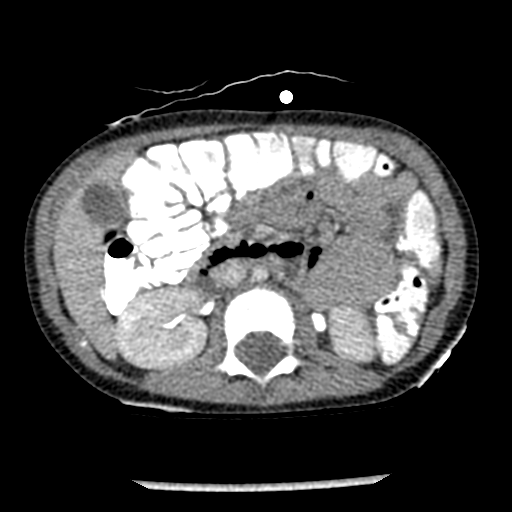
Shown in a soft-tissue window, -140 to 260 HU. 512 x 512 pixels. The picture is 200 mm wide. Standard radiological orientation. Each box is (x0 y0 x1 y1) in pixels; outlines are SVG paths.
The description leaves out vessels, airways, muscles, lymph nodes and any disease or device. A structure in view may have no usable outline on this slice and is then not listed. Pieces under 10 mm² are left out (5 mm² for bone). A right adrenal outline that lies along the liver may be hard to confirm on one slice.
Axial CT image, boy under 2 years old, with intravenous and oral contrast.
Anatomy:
Spinal canal: (236 331 283 374)
Liver: outline M129 147L135 148V155L119 176V184L88 181L79 189L78 198L82 215L101 230L102 299L111 323L115 354L111 360L80 329L64 301L54 263V229L64 202L79 180L108 156Z
Gallbladder: (80 183 127 227)
Spleen: (425 261 441 286)
Duodenum: outline M236 236L260 240L292 238L305 242V255L297 276L291 280L282 268L271 263L232 261L219 276L221 287L217 297H210L185 281L190 270L212 244L221 239Z
Small intestine: outline M329 166H333L347 184L354 183L369 171L383 178L404 169L414 172L419 181L405 203L400 231L394 240L400 261L399 276L369 309L340 301L317 311L288 287L300 275L307 240L332 236L340 229V215L329 204L322 219L306 229L253 224L210 238L205 205L220 192L229 191L240 200L254 190L294 175H313Z
Large intestine: outline M252 130L359 142L391 156L398 165L389 175L379 176L368 170L349 183L332 164L311 174H293L252 189L239 199L229 189L219 191L204 205L210 244L182 282L143 291L113 315L103 297L101 236L105 229L122 225L129 215L121 189V175L138 153L150 146L197 138L220 139L226 134Z; outline M417 188L429 197L435 208L443 250L441 257L423 271L430 299L417 339L399 362L386 365L379 357L373 306L378 298L396 285L400 277L401 261L395 241L402 230L406 204Z
Right kidney: outline M167 286L190 287L201 294V299L183 312L205 322V345L196 357L179 367L167 370L137 367L118 353L114 343V325L123 309L137 296Z
Left kidney: (327 303 376 363)
Skeleton: outline M255 288L273 291L283 297L291 310L294 325L291 344L284 343L270 331L258 330L248 332L233 347V353L237 359L261 381L242 373L230 375L218 368L228 349L224 329L227 307L237 296Z; (263 355 298 381)
Outer skin contour: outline M194 109H317L364 114L408 130L440 158L461 190L471 213L477 235L479 272L475 299L461 336L419 385L385 401L349 407L252 414L169 411L150 405L124 403L107 395L83 379L56 352L34 315L24 269L26 223L36 195L64 159L107 126L136 114Z